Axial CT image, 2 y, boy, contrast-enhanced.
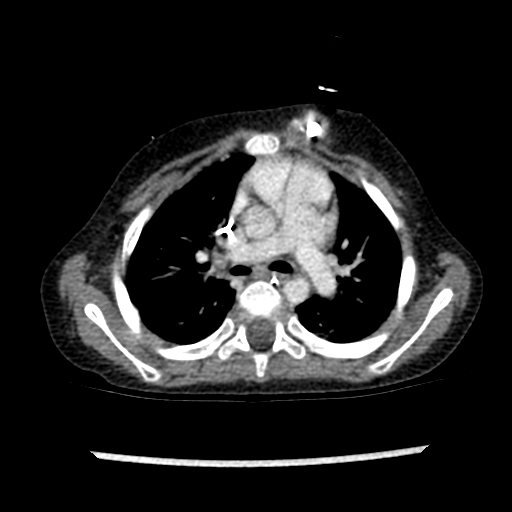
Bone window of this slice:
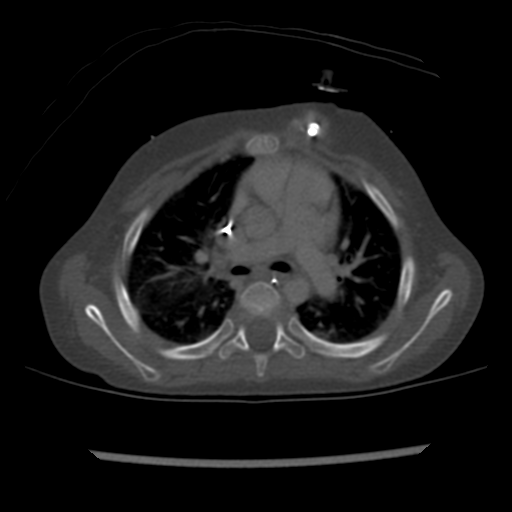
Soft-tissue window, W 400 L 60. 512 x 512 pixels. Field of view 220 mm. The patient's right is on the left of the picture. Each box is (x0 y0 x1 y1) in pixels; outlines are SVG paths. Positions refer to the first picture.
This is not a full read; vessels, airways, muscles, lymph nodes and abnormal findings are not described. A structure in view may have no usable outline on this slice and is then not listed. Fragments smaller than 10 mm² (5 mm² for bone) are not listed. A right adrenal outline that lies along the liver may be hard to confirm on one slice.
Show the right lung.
Outline M236 155L247 157L250 163L235 185L227 212L201 237L193 253L194 265L190 268V278L204 285L224 282L233 291V301L215 329L192 342L172 341L145 323L130 294L128 272L132 255L143 230L170 197L206 169Z.
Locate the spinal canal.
Outline M256 320L267 321L272 326L275 332L273 339L266 345H255L246 334L250 325Z.
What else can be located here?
Left lung: outline M349 189L363 193L389 225L397 241L399 278L393 302L377 319L375 326L360 337L344 339L338 336L333 324L327 327L319 321L313 328H308L300 319L298 307L306 304L310 311L320 316V308L344 299L347 280L357 284L369 281L353 271L368 259L364 252L370 234L368 232L363 237L353 254L347 251L351 227L343 224L340 193L343 190L347 194Z
Heart: outline M276 155H295L313 161L332 184L337 226L330 240L320 249L285 257L271 256L252 247L240 230L234 212L240 185L253 166Z
Esophagus: (269 274 284 288)
Bones: outline M89 303H92L98 307L102 313L107 327L117 341L136 359L153 368L159 374V377L157 379H146L137 366L111 340L109 336L86 315L84 308Z; outline M115 276L118 277L124 286L129 301L137 312L139 323L138 333H134L131 330V328L126 323L121 314L114 286Z; (122 208 149 256); outline M227 318L230 319L233 324L231 333L222 340L210 354L204 357L189 360H179L167 358L158 351L159 349H169L176 346L195 344L204 340L214 333L224 323Z; (218 326 249 359); outline M260 281L268 283L280 296L279 304L267 316L261 314H252L242 306L240 302V295L250 285Z; outline M264 135L275 136L277 138L279 143L277 150L273 154H253L249 152L246 148L248 141L254 136Z; (254 354 267 376); outline M277 322H279L282 325L283 330L288 337L303 347L305 352L302 357L297 358L284 348H281L277 351L273 350V344L276 337Z; outline M293 316L308 332L318 338L335 344L360 342L382 334H385L386 337L380 345L361 357L342 358L326 356L312 350L301 338L290 331L288 328V322Z; outline M363 179L368 184L376 187L387 200L398 219L399 225L397 227L393 225L388 217L367 192L362 182Z; outline M445 288L450 289L452 293L448 303L431 318L420 334L393 361L388 371L385 373H376L373 371L370 368L372 364L386 358L398 350L417 332L426 319L429 309L434 300L438 294Z; outline M408 256L411 257L414 263V279L409 297L399 311L398 298L400 279L404 261Z
Skin surface: outline M316 100L331 102L366 117L388 137L414 171L438 216L476 262L482 281L479 306L465 335L448 357L420 377L385 387L269 396L170 395L134 391L108 383L70 362L57 348L48 330L41 301L42 279L51 260L87 220L126 162L156 136L196 118Z